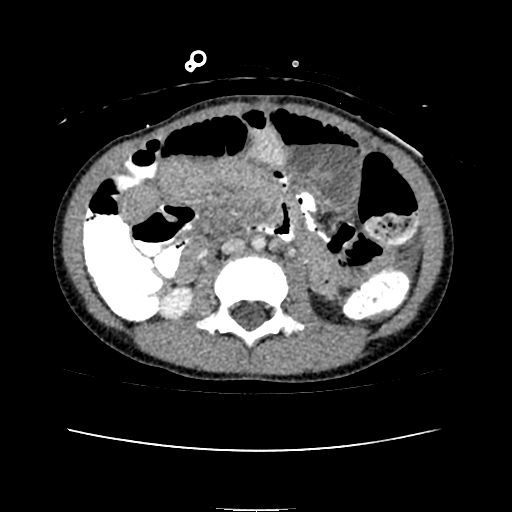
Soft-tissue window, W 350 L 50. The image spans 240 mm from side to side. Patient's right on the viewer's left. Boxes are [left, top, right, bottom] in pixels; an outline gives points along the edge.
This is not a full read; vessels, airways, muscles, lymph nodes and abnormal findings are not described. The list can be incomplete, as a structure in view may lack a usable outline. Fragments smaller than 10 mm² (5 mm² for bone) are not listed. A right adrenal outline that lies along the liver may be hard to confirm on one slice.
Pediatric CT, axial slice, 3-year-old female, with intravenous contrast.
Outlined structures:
| Label | Position |
|---|---|
| Large intestine | outline 108,176 119,188 119,210 133,246 153,263 167,282 156,310 142,321 124,319 110,309 86,264 83,247 86,207 95,188; outline 302,191 309,192 313,197 317,207 317,212 315,215 317,222 326,233 329,234 335,225 342,220 352,222 355,225 357,231 356,236 340,253 334,254 329,251 307,228 294,197 298,192; outline 389,268 400,269 409,279 409,290 401,304 388,315 374,320 363,321 348,317 344,313 343,305 349,293 374,273; outline 371,150 384,151 407,177 416,193 420,209 419,225 414,236 405,243 381,243 365,230 357,217 360,163 363,155 |
| Small intestine | outline 258,107 282,107 315,116 344,129 362,144 350,214 331,211 306,189 295,191 293,200 306,229 332,256 341,255 363,232 384,246 396,248 403,258 400,264 376,269 358,282 324,295 312,288 302,252 296,246 262,231 233,235 205,246 197,253 196,273 187,282 169,279 151,258 138,250 131,228 122,215 122,190 113,175 133,150 147,138 195,120 |
| Right kidney | outline 180,287 185,287 190,290 190,306 182,315 174,318 167,318 160,311 160,303 166,294 |
| Bones | outline 247,257 264,258 279,266 287,285 287,292 279,308 285,316 300,324 303,327 301,329 288,332 281,327 276,333 264,334 248,343 231,331 221,332 216,328 211,332 197,325 215,315 220,309 221,301 214,287 221,271 230,262 with a hole 241,299 266,301 276,308 276,312 258,328 247,332 227,313 227,308 |
| Skin surface | outline 236,94 307,96 352,112 409,143 434,176 445,199 452,227 453,257 449,280 436,311 424,328 385,359 346,377 316,383 191,379 147,365 115,350 89,330 67,302 54,266 53,232 62,198 84,164 117,138 158,124 199,102 |